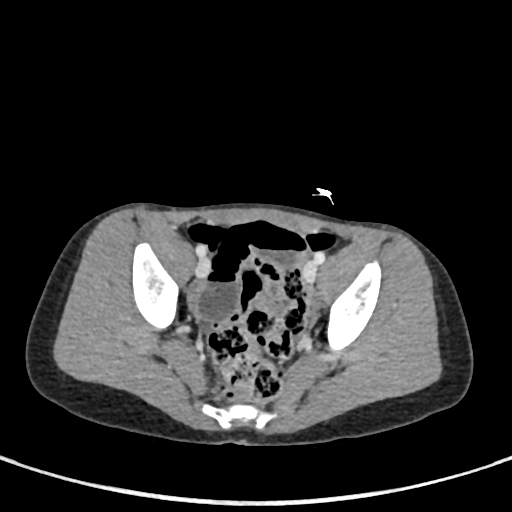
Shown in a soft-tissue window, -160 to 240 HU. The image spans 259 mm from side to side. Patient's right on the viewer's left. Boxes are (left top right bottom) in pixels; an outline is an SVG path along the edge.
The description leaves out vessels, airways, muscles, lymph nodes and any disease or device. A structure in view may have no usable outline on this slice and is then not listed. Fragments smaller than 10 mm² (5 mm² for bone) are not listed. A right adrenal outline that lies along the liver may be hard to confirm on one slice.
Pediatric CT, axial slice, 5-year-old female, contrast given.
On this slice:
Small intestine: outline M255 219H267L298 232L310 257L303 265L293 263L283 267L280 287L285 307L279 314L254 305L234 323L205 329L190 310L186 292L192 282L210 272V256L205 245L186 237L185 229L194 221L232 224Z. Large intestine at outline M294 265L301 268V275L310 295V311L307 328L297 340L294 352L287 362L279 364L256 353H245L226 361L214 373L207 350L208 333L239 322L248 311L257 306L279 316L287 307L282 285L283 272L286 267Z; outline M313 231H330L334 233L337 236V241L335 245L328 249L312 252L306 243L303 235L305 233Z. Rectum: outline M247 355L263 358L284 371L285 376L279 396L268 403H240L217 400L214 397L213 387L218 372L232 360Z. Bones at outline M140 244H147L150 247L159 263L177 286L175 314L171 322L164 327H157L150 323L136 304L133 285V263L135 250Z; outline M205 406H210L215 409L225 411L229 410L234 406H250L255 409L258 414H266L270 417L260 427L257 425V421L254 417H235L230 420L228 426L224 427L214 417L204 412L203 408Z; outline M371 263L377 264L380 272L379 290L373 311L362 330L351 342L340 349H334L328 340L331 307L364 267Z. The skin surface is at outline M132 203L187 207L230 203L285 205L349 220L388 224L407 232L440 261L457 292L472 347L473 367L467 390L451 407L399 429L366 438L279 449L233 445L199 447L147 439L87 421L62 409L40 394L28 375L26 340L32 316L56 260L75 232L99 214Z.